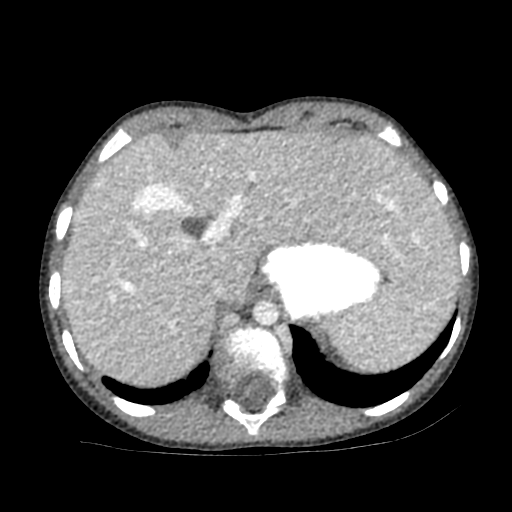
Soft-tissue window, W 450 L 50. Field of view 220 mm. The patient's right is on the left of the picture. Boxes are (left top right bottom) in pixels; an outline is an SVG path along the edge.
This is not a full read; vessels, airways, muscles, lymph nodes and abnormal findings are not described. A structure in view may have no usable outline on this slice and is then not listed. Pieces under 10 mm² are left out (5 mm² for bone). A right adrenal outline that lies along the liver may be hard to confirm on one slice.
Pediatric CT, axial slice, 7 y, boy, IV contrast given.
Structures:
| Label | Position |
|---|---|
| Vertebral canal | (238 376 270 408) |
| Right lung | outline M204 363L207 366V372L203 382L199 386L184 393L180 397L171 401H166L164 403H140L138 401H131L121 397L104 382V379L108 378L123 386H128L136 390H155L158 388H165L180 380H187L190 375L201 364Z; area 2.8 cm² |
| Left lung | outline M293 326L308 333L326 362L339 370L359 376H380L393 372L421 356L448 326L450 333L435 360L410 387L386 401L352 407L325 399L306 384L292 355Z; area 9.1 cm² |
| Liver | outline M310 124L336 126L373 135L400 151L420 173L437 198L455 241L461 272L455 307L451 309L439 302L426 301L388 281L378 261L337 239L286 240L270 245L261 253L245 301L218 318L203 357L185 375L161 385L141 387L94 367L81 351L68 321L62 296L61 270L66 239L78 203L97 171L133 142L162 128L257 132Z; area 117.6 cm² |
| Spleen | outline M385 284L425 303L442 306L451 315L435 339L413 359L386 371H360L337 355L318 326L366 307L380 294Z; area 12.9 cm² |
| Stomach | outline M306 240L334 241L374 261L380 267L382 277L373 299L313 324L287 319L281 302L261 277L260 260L273 246Z; area 14.2 cm² |
| Bone | (49 273 60 306); (56 208 71 237); (62 332 79 365); (100 130 129 160); (115 398 152 416); outline M279 390H281L283 393V402L278 407L277 410L259 426L257 431L253 434L250 433L243 424L228 414L224 409V404L229 400L234 402L239 409L245 414L261 413Z; outline M248 328L265 330L276 339L285 367L284 376L280 382H278L269 371L253 366L246 357H237L230 350L231 335L239 329Z; (367 394 407 415); (380 127 399 145); (434 182 447 202); (446 322 459 351); (460 244 469 271) |
| Body surface (skin) | outline M308 96L346 98L368 104L389 115L410 134L455 194L475 245L478 290L467 335L450 371L434 393L402 419L372 433L326 445L204 451L163 447L121 431L89 408L72 390L54 359L46 336L39 300V276L46 232L60 196L103 133L136 108L161 101H192L233 110H252Z |